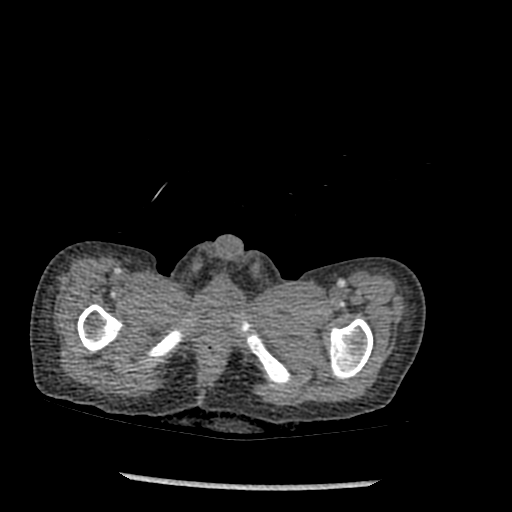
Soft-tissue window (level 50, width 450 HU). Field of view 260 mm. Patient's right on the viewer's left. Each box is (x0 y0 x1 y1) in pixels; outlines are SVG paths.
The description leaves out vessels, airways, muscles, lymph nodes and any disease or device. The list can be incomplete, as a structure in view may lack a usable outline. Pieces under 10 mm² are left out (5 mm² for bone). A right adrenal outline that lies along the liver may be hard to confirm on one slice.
CT, axial slice, 3 y, boy, with intravenous and oral contrast.
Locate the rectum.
At (193 332 230 367).
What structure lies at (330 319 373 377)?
Left proximal femur.
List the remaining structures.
Right proximal femur: (77 304 121 350)
Other bones: (151 330 180 356); outline M252 335H255L260 340L265 350L285 368L289 375L286 381L277 382L270 378L264 368L263 363L248 343V338Z
Outer skin contour: outline M221 236L236 238L262 253L289 276L362 257L388 258L407 267L423 293L425 322L417 353L390 400L371 412L340 421L232 434L109 413L57 399L38 386L30 350L31 310L40 278L59 252L85 241L113 242L143 250L161 266L169 267L195 246Z